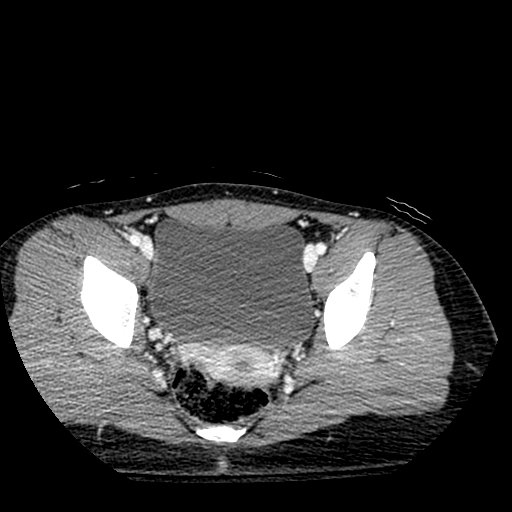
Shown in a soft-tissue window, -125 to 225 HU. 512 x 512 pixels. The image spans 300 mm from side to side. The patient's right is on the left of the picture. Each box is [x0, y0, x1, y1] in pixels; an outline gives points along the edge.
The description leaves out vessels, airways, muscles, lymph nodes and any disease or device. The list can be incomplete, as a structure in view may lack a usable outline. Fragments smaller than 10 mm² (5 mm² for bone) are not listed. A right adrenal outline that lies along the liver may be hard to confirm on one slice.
Axial CT, 13 y, girl, with intravenous contrast.
Structures:
| Organ or tissue | Where |
|---|---|
| Urinary bladder | outline 165,219 197,226 237,229 289,226 296,230 304,241 302,266 315,317 310,333 289,350 270,352 258,343 223,339 181,342 172,332 163,331 150,313 148,284 154,262 155,228 |
| Rectum | outline 187,361 195,362 203,373 225,383 264,386 271,396 269,407 248,419 224,425 207,425 191,419 179,409 169,386 169,376 173,366 |
| Uterus and cervix | outline 202,341 257,344 270,354 277,351 287,353 274,385 268,387 255,382 233,383 204,372 194,360 189,359 183,362 180,360 177,352 179,345 |
| Skeleton | outline 87,256 96,258 136,287 138,298 134,316 134,331 127,347 113,347 116,344 92,325 84,309 80,292 83,285 83,265; [197, 426, 245, 441]; outline 367,251 374,255 375,265 366,319 362,328 342,348 331,349 324,329 325,303 332,290 353,272 |
| Outer skin contour | outline 198,182 272,186 382,210 427,233 461,265 491,319 497,337 495,346 477,384 455,416 406,463 384,475 311,481 135,481 84,446 48,406 20,356 10,328 1,289 1,243 33,220 61,208 119,201 |